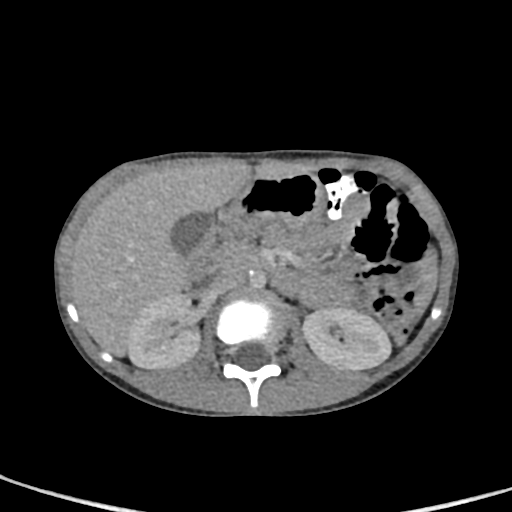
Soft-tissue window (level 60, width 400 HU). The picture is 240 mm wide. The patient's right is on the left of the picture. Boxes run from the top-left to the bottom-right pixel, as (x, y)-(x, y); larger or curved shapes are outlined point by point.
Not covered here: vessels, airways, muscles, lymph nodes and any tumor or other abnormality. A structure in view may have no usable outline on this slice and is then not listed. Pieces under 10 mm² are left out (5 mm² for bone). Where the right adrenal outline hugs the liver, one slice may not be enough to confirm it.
Axial CT, boy aged 7, with contrast.
Anatomy:
[{"structure": "liver", "location": ["outline (204, 165) (273, 165) (299, 169) (282, 175) (254, 174) (236, 195) (222, 205) (191, 208) (171, 222) (168, 243) (186, 265) (182, 287) (154, 298) (135, 313) (127, 331) (125, 352) (117, 357) (90, 334) (77, 306) (72, 264) (80, 231) (96, 208) (128, 181) (150, 172)"]},
{"structure": "right kidney", "location": ["outline (173, 293) (183, 293) (190, 298) (191, 302) (186, 314) (170, 325) (173, 329) (171, 337) (190, 326) (197, 327) (200, 334) (197, 351) (190, 359) (173, 367) (152, 369) (135, 365) (128, 354) (130, 328) (135, 317) (149, 303)"]},
{"structure": "gallbladder", "location": ["outline (193, 209) (204, 209) (209, 211) (214, 217) (214, 225) (211, 232) (191, 254) (188, 257) (184, 257) (176, 252) (173, 248) (170, 241) (170, 229) (173, 222) (180, 215)"]},
{"structure": "duodenum", "location": ["outline (212, 238) (219, 240) (221, 243) (212, 259) (212, 265) (218, 271) (219, 277) (214, 285) (205, 293) (199, 296) (192, 296) (184, 289) (185, 280) (200, 258) (207, 242)", "outline (279, 269) (292, 270) (295, 272) (297, 276) (297, 288) (294, 294) (291, 296) (287, 296) (282, 293) (274, 286) (270, 280) (270, 272)"]},
{"structure": "pancreas", "location": ["outline (229, 239) (242, 240) (252, 244) (257, 251) (267, 260) (267, 263) (260, 268) (221, 270) (214, 264) (214, 259) (224, 241)"]},
{"structure": "stomach", "location": ["outline (300, 172) (311, 173) (322, 190) (323, 211) (315, 220) (302, 226) (270, 223) (253, 235) (238, 233) (224, 222) (223, 215) (228, 205) (254, 178) (275, 178)"]},
{"structure": "spinal canal", "location": ["outline (247, 343) (258, 344) (267, 353) (266, 361) (258, 368) (247, 369) (238, 365) (234, 360) (235, 350) (240, 345)"]},
{"structure": "small intestine", "location": ["outline (381, 179) (404, 191) (429, 226) (431, 242) (417, 287) (401, 287) (390, 274) (377, 275) (365, 283) (367, 304) (364, 310) (335, 305) (321, 309) (306, 306) (296, 296) (299, 271) (320, 261) (342, 258) (346, 255) (345, 250) (336, 246) (310, 252) (276, 249) (264, 242) (265, 229) (273, 224) (302, 228) (318, 220) (338, 222) (343, 217) (348, 197) (371, 193)"]},
{"structure": "left kidney", "location": ["outline (327, 308) (355, 310) (373, 319) (389, 340) (388, 356) (379, 364) (362, 369) (339, 368) (319, 358) (306, 341) (303, 326) (310, 314)"]},
{"structure": "large intestine", "location": ["outline (323, 166) (338, 168) (344, 172) (357, 169) (367, 170) (376, 175) (377, 183) (367, 193) (354, 192) (347, 196) (343, 202) (341, 217) (334, 220) (329, 218) (326, 214) (326, 198) (324, 190) (315, 172) (317, 168)", "outline (381, 276) (391, 276) (396, 280) (397, 285) (401, 289) (411, 288) (415, 292) (415, 304) (407, 314) (407, 320) (412, 326) (411, 332) (408, 335) (392, 335) (368, 308) (369, 290) (367, 283) (369, 280)"]},
{"structure": "spleen", "location": ["(395, 336)-(406, 345)", "outline (432, 248) (435, 250) (436, 253) (437, 264) (435, 288) (429, 302) (422, 313) (415, 321) (412, 322) (409, 319) (408, 315) (416, 307) (418, 290) (424, 263) (429, 251)"]},
{"structure": "bones", "location": ["(68, 305)-(77, 321)", "(102, 354)-(111, 361)", "outline (240, 300) (261, 303) (265, 306) (270, 314) (270, 322) (267, 326) (268, 329) (263, 334) (264, 337) (262, 338) (245, 339) (237, 343) (226, 343) (217, 333) (220, 315) (226, 306)", "outline (226, 364) (236, 365) (246, 371) (255, 371) (265, 365) (275, 364) (279, 367) (280, 372) (275, 376) (271, 375) (265, 378) (261, 382) (257, 392) (257, 405) (252, 406) (250, 392) (246, 384) (239, 378) (229, 378) (224, 375) (223, 371) (224, 366)", "(432, 310)-(439, 317)"]},
{"structure": "skin surface", "location": ["outline (280, 149) (343, 151) (386, 157) (409, 168) (431, 191) (449, 222) (458, 254) (453, 307) (434, 346) (406, 376) (382, 393) (350, 407) (311, 415) (220, 417) (180, 413) (141, 401) (107, 381) (76, 349) (64, 327) (56, 301) (56, 243) (78, 199) (106, 172) (139, 158) (182, 151)"]}]